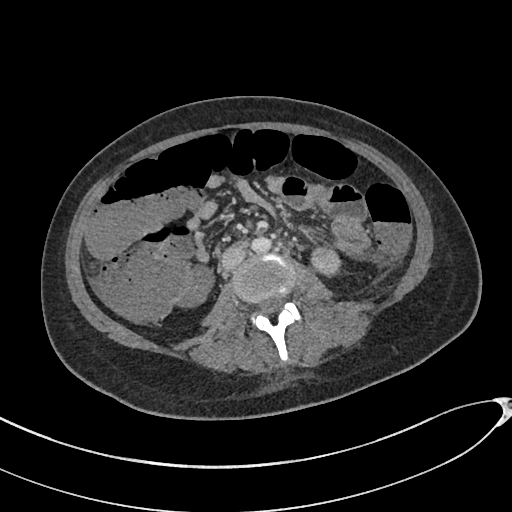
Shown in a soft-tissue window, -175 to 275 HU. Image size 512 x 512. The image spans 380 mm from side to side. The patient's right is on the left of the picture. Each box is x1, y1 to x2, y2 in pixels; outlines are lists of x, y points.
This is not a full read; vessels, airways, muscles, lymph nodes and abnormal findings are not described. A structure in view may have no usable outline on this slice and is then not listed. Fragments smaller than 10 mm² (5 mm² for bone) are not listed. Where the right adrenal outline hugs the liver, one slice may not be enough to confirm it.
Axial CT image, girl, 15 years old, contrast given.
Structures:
[{"structure": "small bowel", "location": ["outline [209, 199, 212, 199, 217, 202, 218, 208, 211, 217, 203, 220, 200, 223, 200, 226, 204, 233, 206, 249, 209, 253, 208, 260, 206, 262, 201, 262, 197, 259, 196, 255, 194, 234, 186, 222]", "outline [214, 174, 245, 179, 250, 186, 275, 210, 276, 218, 261, 206, 244, 198, 235, 184, 229, 184, 224, 181, 216, 187, 208, 187, 207, 184]", "outline [270, 174, 297, 174, 323, 186, 340, 182, 354, 185, 361, 192, 363, 199, 367, 216, 363, 227, 371, 239, 369, 248, 360, 256, 341, 252, 330, 234, 329, 227, 332, 220, 330, 216, 318, 207, 303, 210, 290, 207, 266, 186, 266, 178]"]},
{"structure": "large bowel", "location": ["outline [242, 127, 276, 128, 291, 135, 303, 132, 329, 136, 353, 150, 359, 157, 359, 165, 352, 176, 338, 181, 319, 177, 290, 158, 272, 169, 246, 176, 212, 173, 205, 186, 205, 200, 201, 206, 193, 213, 185, 210, 172, 222, 186, 226, 192, 234, 194, 254, 191, 261, 210, 265, 214, 270, 216, 282, 209, 297, 195, 308, 174, 306, 156, 325, 141, 325, 123, 319, 99, 298, 86, 274, 87, 265, 97, 259, 84, 246, 84, 228, 92, 205, 132, 162, 202, 134, 220, 131, 231, 136]", "outline [376, 180, 384, 180, 396, 185, 404, 193, 411, 209, 412, 239, 407, 254, 401, 261, 388, 261, 375, 245, 374, 229, 363, 194, 366, 186]"]},
{"structure": "left kidney", "location": ["x1=310 y1=246 x2=340 y2=278"]},
{"structure": "bone", "location": ["outline [287, 303, 292, 303, 295, 306, 299, 314, 299, 319, 295, 319, 285, 327, 284, 341, 287, 352, 287, 359, 283, 360, 279, 354, 277, 346, 272, 337, 265, 330, 260, 329, 252, 319, 255, 319, 259, 315, 261, 315, 266, 317, 269, 322, 273, 326, 275, 326, 278, 324, 278, 316, 285, 308, 284, 306]", "x1=263 y1=255 x2=283 y2=264"]},
{"structure": "body surface (skin)", "location": ["outline [231, 96, 291, 98, 347, 112, 396, 138, 433, 171, 463, 215, 479, 258, 479, 304, 464, 331, 421, 363, 393, 377, 325, 403, 249, 419, 175, 419, 152, 415, 91, 387, 68, 369, 48, 336, 40, 293, 44, 245, 64, 192, 97, 153, 135, 126, 178, 106]"]}]